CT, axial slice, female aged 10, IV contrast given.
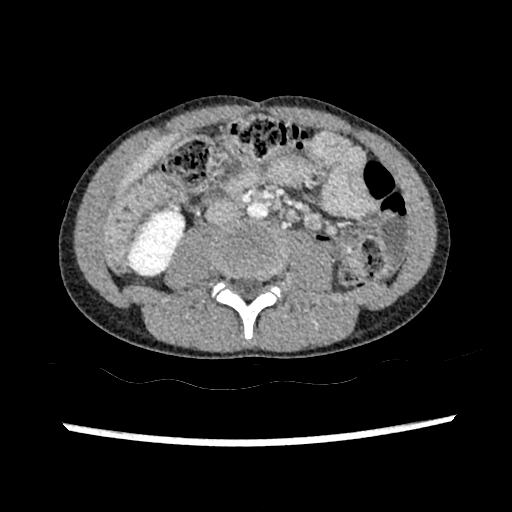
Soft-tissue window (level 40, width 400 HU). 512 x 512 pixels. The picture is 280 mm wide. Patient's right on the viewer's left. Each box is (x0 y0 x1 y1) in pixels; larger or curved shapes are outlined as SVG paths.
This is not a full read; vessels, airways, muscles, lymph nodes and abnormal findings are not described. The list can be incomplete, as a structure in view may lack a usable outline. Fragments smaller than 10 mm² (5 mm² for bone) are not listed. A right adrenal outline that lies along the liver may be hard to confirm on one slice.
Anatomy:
Liver: outline M175 133H182L183 135L172 141L147 168L131 182L119 190V181L137 157L159 138Z
Small bowel: outline M304 126L323 128L347 137L378 156L396 177L409 214L407 249L396 269L390 264L379 238L372 233L360 237L343 259L323 250L311 238V231L341 235L349 232L353 225L349 220L335 217L314 205L307 197L308 185L298 188L262 185L241 191L232 198L204 205L200 202V196L212 185L225 159L235 157L263 164L297 141Z
Large bowel: outline M251 113L292 120L299 127V136L262 161L234 155L225 157L204 191L179 207L158 208L140 223L127 248L126 265L129 270L123 275L112 272L103 257L102 230L108 208L118 193L181 139L208 132L228 120Z; (338 235 391 288)
Right kidney: outline M166 208L176 210L183 216V233L166 267L154 275L143 276L128 264L130 247L142 223L155 212Z
Bone: outline M219 283H222L224 285L222 288L223 290L228 289L232 293L237 295L247 306L250 305L260 295L266 292H270L273 287L279 289V295L275 297L276 300L271 305L263 307L255 316L252 326V336L250 338L247 339L244 335V324L239 312L230 305L222 303L216 299L221 290H218L213 295L214 287Z
Body surface (skin): outline M216 95L250 99L291 95L320 100L377 126L413 155L434 183L449 227L445 273L433 297L416 316L377 340L325 355L196 359L131 345L103 331L82 314L64 287L58 260L62 218L78 180L102 150L126 130L183 102Z